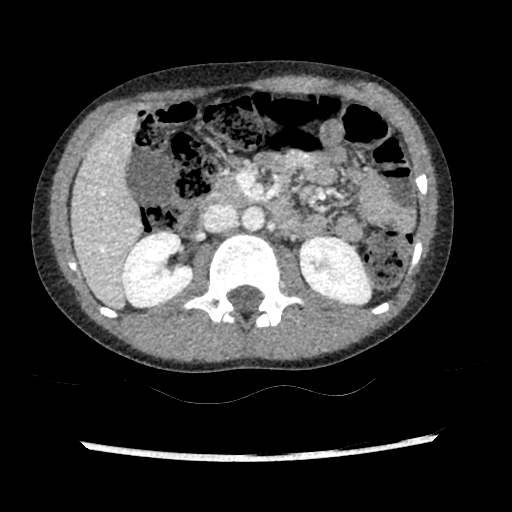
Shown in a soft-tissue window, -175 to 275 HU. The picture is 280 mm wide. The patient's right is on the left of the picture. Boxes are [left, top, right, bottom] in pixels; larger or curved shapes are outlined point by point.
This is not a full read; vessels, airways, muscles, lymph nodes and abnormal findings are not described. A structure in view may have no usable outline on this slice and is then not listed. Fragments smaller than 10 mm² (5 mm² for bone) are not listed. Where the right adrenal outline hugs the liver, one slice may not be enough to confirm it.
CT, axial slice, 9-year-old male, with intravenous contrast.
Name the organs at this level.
Liver, right kidney, gallbladder, large intestine, duodenum, pancreas, spinal canal, small intestine and left kidney.
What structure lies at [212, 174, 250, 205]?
Pancreas.
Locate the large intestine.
Outline 252,89 331,95 341,98 343,104 332,115 302,126 312,131 322,145 321,149 310,151 298,148 290,148 284,153 258,149 242,151 224,143 197,119 187,122 183,128 227,172 214,181 205,197 191,204 174,232 143,233 139,205 160,208 170,202 174,190 174,166 162,153 132,146 137,111 180,100 208,103; outline 376,229 413,233 415,235 414,247 405,275 401,283 395,289 389,291 376,291 372,288 359,250 364,237 370,231.
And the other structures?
Liver: outline 130,112 135,113 135,119 122,176 138,209 140,234 121,263 124,306 115,310 95,296 80,268 71,233 70,199 87,151 107,128
Right kidney: outline 159,232 176,234 180,240 177,251 167,258 168,269 171,271 178,264 188,265 192,271 192,279 166,301 150,307 136,307 128,301 124,292 123,265 129,252 139,240
Gallbladder: [125, 150, 172, 206]
Duodenum: [178, 203, 203, 240]; [264, 198, 290, 223]
Spinal canal: [228, 284, 262, 310]
Small intestine: outline 348,101 375,108 399,135 413,175 417,197 416,227 413,231 402,231 369,224 356,243 333,234 288,241 277,233 276,228 288,220 294,210 317,214 334,223 341,214 356,212 359,206 357,185 342,175 331,184 315,184 295,172 287,195 283,196 279,194 272,173 259,167 254,156 258,152 281,155 291,149 322,151 320,125 339,115
Left kidney: outline 319,236 339,238 356,251 371,291 371,296 364,303 353,305 340,301 316,291 308,283 300,268 300,248 307,240
Bones: [69, 262, 75, 269]; [100, 307, 116, 317]; outline 237,235 254,236 267,243 276,260 280,292 289,298 299,298 302,302 285,306 280,320 274,326 257,325 256,320 266,312 259,309 264,294 259,288 249,284 238,285 226,293 233,307 228,313 233,318 231,322 214,321 205,310 184,306 208,290 210,265 214,254 227,239; [372, 303, 388, 313]; [412, 243, 421, 264]; [416, 174, 427, 193]
Skin surface: outline 262,60 310,61 362,70 393,85 421,113 441,147 453,193 451,246 435,290 421,309 386,339 352,357 312,369 170,371 138,363 104,347 60,310 44,287 34,260 32,208 38,180 52,149 70,123 92,101 133,78 179,66